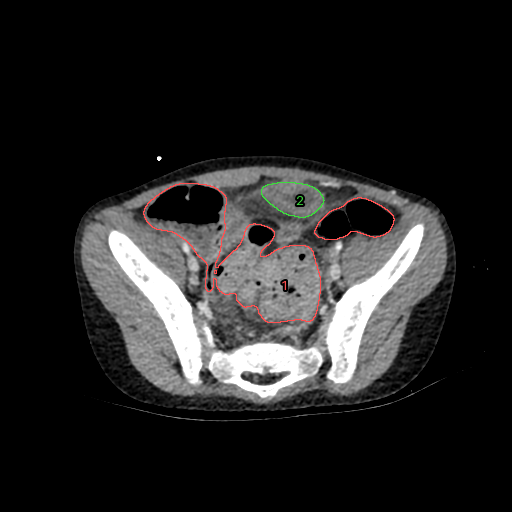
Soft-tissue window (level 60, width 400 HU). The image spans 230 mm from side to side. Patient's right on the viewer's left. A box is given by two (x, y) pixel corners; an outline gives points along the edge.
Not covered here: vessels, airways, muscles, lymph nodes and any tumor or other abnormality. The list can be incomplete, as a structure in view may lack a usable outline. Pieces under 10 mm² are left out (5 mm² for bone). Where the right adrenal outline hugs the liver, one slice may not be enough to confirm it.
Axial CT, male, 5 years old, contrast-enhanced.
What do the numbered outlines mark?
1: large intestine
2: urinary bladder
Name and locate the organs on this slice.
Large intestine: outline (179, 183) (210, 185) (226, 197) (225, 230) (216, 267) (237, 247) (246, 227) (253, 223) (274, 231) (261, 256) (289, 245) (311, 248) (320, 276) (319, 300) (312, 320) (267, 322) (255, 306) (244, 307) (234, 293) (219, 291) (214, 278) (212, 289) (206, 290) (206, 263) (184, 239) (171, 231) (152, 227) (143, 214) (151, 199); (314, 197)-(394, 239)
Urinary bladder: (261, 182)-(324, 217)
Rectum: (262, 325)-(298, 338)
Bones: outline (112, 231) (129, 238) (176, 286) (191, 309) (192, 321) (201, 346) (199, 357) (202, 364) (196, 383) (191, 383) (185, 375) (165, 324) (153, 304) (114, 257) (108, 242); (203, 326)-(212, 345); outline (262, 343) (289, 346) (299, 351) (315, 348) (321, 355) (321, 362) (307, 376) (281, 387) (274, 395) (265, 397) (245, 390) (234, 383) (220, 381) (208, 367) (212, 354) (215, 352) (229, 355) (244, 346) with a hole (244, 370) (257, 372) (288, 370) (290, 373) (274, 384) (262, 386) (243, 380) (239, 375); outline (418, 224) (422, 225) (423, 233) (416, 254) (407, 269) (372, 310) (361, 335) (351, 376) (344, 382) (335, 382) (328, 377) (332, 368) (332, 358) (326, 338) (336, 304) (351, 289) (361, 285) (380, 270) (409, 231)
Skin surface: outline (234, 156) (289, 156) (324, 162) (421, 196) (439, 210) (448, 225) (455, 250) (453, 289) (437, 343) (425, 366) (409, 384) (386, 397) (358, 404) (274, 412) (214, 413) (143, 403) (123, 393) (108, 378) (86, 332) (76, 280) (74, 242) (82, 218) (95, 204) (112, 195) (198, 162)